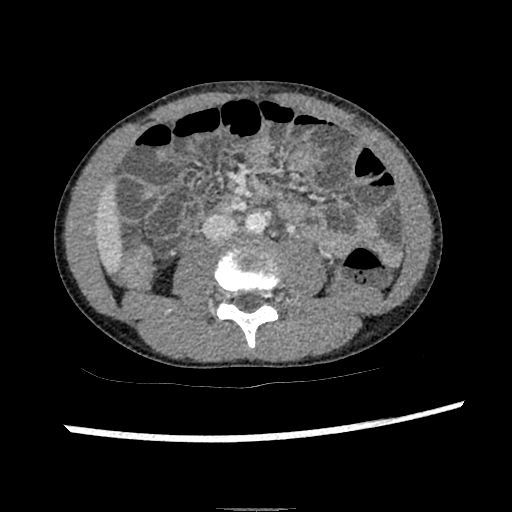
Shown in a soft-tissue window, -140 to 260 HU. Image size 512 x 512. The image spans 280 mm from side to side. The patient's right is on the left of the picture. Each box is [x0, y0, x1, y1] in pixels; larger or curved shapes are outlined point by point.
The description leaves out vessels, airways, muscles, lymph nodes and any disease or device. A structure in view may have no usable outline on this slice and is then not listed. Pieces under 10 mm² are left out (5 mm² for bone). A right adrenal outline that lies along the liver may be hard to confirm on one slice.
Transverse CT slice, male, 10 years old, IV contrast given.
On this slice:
Liver: [95, 181, 121, 273]
Large intestine: [112, 244, 155, 293]; [335, 247, 396, 289]
Small intestine: outline 245,98 272,100 337,122 374,150 393,175 399,193 404,244 398,267 388,265 372,248 361,244 352,246 341,258 332,255 309,241 295,224 278,213 275,205 284,198 310,199 316,206 337,199 334,191 312,190 301,172 286,168 290,150 286,144 271,154 270,164 264,168 250,160 244,145 194,159 185,169 185,186 199,194 217,193 217,203 201,223 199,232 187,237 179,245 176,255 162,261 157,259 147,243 140,242 126,250 123,248 115,179 120,162 139,135 160,122
Spinal canal: [235, 293, 262, 313]
Skeleton: outline 229,252 234,254 231,258 234,260 239,270 243,272 255,273 261,271 265,276 271,274 278,280 275,285 269,289 259,289 256,287 250,289 242,288 236,291 224,289 218,283 215,277 215,272 218,267 218,263; outline 222,303 232,304 244,313 252,313 263,305 268,305 276,311 278,317 275,320 266,321 256,328 255,345 253,347 250,347 245,338 243,330 234,320 220,319 218,317 217,309
Outer skin contour: outline 247,80 304,84 340,96 373,115 403,143 423,172 439,211 441,255 437,271 424,299 400,327 371,347 349,357 318,365 283,368 201,369 161,363 109,337 70,297 61,279 54,251 54,227 60,199 88,150 126,116 183,88 210,82